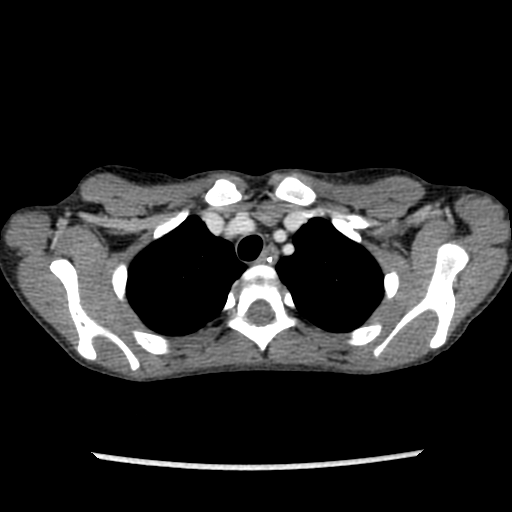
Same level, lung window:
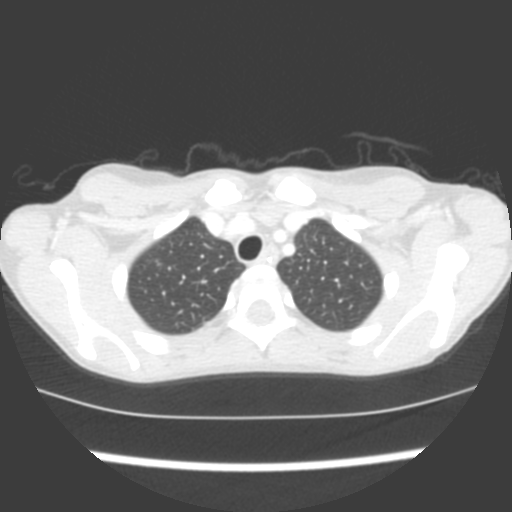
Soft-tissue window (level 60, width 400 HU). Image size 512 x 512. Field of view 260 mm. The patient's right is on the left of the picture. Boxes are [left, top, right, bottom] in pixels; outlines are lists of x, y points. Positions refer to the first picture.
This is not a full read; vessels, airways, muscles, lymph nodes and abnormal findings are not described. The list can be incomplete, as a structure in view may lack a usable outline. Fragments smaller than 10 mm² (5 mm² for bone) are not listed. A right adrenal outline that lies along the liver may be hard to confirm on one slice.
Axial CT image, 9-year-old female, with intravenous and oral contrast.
Structures:
Spinal canal at [246, 299, 273, 323]. Right lung at outline 190,216 197,216 214,236 227,240 235,249 244,238 253,235 261,239 261,249 254,259 244,262 244,270 231,284 215,317 190,333 167,335 150,328 130,304 126,293 128,270 141,251; 25.8 cm². Left lung at outline 315,217 328,220 344,236 362,245 373,256 383,275 383,296 379,304 361,325 349,331 327,331 305,319 276,271 279,259 294,251 293,235; 21.8 cm². Esophagus: [258, 243, 277, 264]. Bones at outline 58,259 66,260 76,271 79,304 85,314 97,325 113,334 124,343 138,361 139,365 135,369 132,369 123,350 114,341 103,334 97,334 91,338 91,344 96,354 95,358 90,359 85,357 78,351 79,335 69,311 66,289 61,280 50,269 51,263; [112, 265, 126, 298]; [134, 331, 166, 353]; [154, 212, 187, 237]; [205, 179, 241, 206]; [225, 293, 234, 308]; outline 258,265 268,266 273,270 274,277 266,281 269,285 276,288 280,295 285,314 294,321 293,325 279,331 263,349 252,339 229,325 230,321 237,315 239,297 242,290 252,283 251,280 247,280 243,276 248,270 with a hole 258,297 266,299 271,304 276,314 276,320 272,324 257,327 248,324 244,320 243,315 249,304; [275, 177, 315, 205]; [284, 293, 293, 306]; outline 338,215 356,215 368,224 363,228 353,229 359,235 359,241 349,237 334,225 332,220; [350, 325, 380, 345]; outline 444,244 454,244 460,247 467,255 465,265 455,275 452,282 455,304 445,340 437,347 430,346 430,341 436,332 439,319 437,313 428,308 403,325 383,349 375,355 375,349 390,335 404,316 425,297 434,272 438,249; [384, 272, 398, 297]. Skin surface: outline 111,165 172,175 210,170 260,173 285,168 341,171 387,167 411,172 432,182 481,190 497,199 510,213 510,281 447,349 424,363 404,369 375,374 237,371 156,381 133,381 100,373 73,359 39,325 1,278 0,239 1,224 15,212 55,202 88,173.